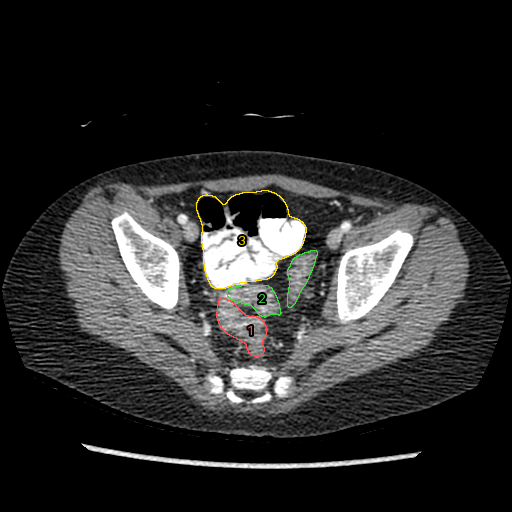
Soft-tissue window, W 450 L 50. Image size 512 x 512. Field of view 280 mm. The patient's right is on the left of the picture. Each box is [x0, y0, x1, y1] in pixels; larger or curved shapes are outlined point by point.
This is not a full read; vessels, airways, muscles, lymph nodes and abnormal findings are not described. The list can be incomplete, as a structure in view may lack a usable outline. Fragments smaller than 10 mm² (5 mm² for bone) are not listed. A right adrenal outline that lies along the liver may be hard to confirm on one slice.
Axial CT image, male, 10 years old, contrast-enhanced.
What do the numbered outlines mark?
1: rectum
2: large bowel
3: small bowel
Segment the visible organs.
Small bowel: outline 261,190 279,195 289,215 303,222 306,227 303,243 295,253 276,262 277,268 271,277 214,288 204,270 202,225 196,202 207,194 224,204 235,194; area 23.9 cm²
Rectum: outline 221,297 233,302 246,315 256,316 264,322 266,326 266,334 262,341 264,351 261,355 251,355 243,342 227,334 221,328 216,317 217,304; area 5.0 cm²
Large bowel: [226, 285, 281, 317]; outline 310,250 317,251 314,265 295,303 291,307 288,307 287,293 289,279 287,275 287,269 294,257; area 6.6 cm²
Bone: outline 125,212 148,233 170,245 178,257 178,298 171,308 161,306 143,293 122,259 111,223; [209, 376, 223, 394]; [227, 391, 241, 402]; [230, 366, 270, 389]; [253, 394, 270, 402]; [275, 377, 289, 395]; outline 397,230 410,234 412,244 394,280 369,311 355,319 343,321 338,317 337,307 337,278 342,258 350,250 375,244
Body surface (skin): outline 222,150 268,150 372,167 426,188 462,214 510,269 510,298 489,359 474,386 462,396 426,411 324,435 271,438 193,431 134,417 31,369 22,358 12,332 1,298 1,277 22,238 42,212 66,191 101,172 157,158